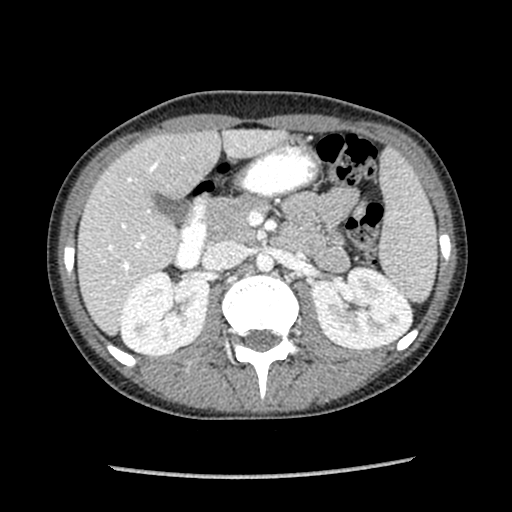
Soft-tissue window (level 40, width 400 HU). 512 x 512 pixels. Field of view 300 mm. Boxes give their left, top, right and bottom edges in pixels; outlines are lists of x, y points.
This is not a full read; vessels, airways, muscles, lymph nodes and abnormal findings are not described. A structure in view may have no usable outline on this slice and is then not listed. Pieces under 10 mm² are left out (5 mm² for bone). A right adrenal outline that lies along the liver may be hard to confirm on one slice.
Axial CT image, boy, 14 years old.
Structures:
[{"structure": "liver", "location": ["outline (198, 130) (213, 130) (217, 135) (217, 160) (180, 197) (158, 190) (149, 192) (153, 206) (175, 229) (173, 256) (169, 263) (143, 275) (130, 287) (123, 301) (117, 329) (111, 335) (101, 329) (89, 313) (78, 276) (78, 235) (90, 192) (118, 157) (148, 136)", "left=223, top=130, right=287, bottom=157"]},
{"structure": "right kidney", "location": ["outline (155, 272) (163, 272) (174, 281) (196, 275) (208, 286) (207, 308) (200, 334) (192, 342) (168, 354) (135, 351) (123, 342) (120, 333) (120, 323) (130, 291) (141, 279)"]},
{"structure": "gallbladder", "location": ["left=150, top=192, right=191, bottom=223"]},
{"structure": "duodenum", "location": ["outline (202, 196) (211, 196) (212, 198) (205, 214) (205, 246) (198, 263) (192, 269) (180, 269) (174, 265) (178, 230) (190, 219) (194, 209) (194, 200)"]},
{"structure": "large bowel", "location": ["left=193, top=179, right=215, bottom=195", "left=216, top=161, right=231, bottom=173", "outline (332, 131) (357, 132) (370, 139) (378, 147) (376, 182) (374, 184) (362, 179) (353, 187) (345, 187) (331, 179) (331, 167) (320, 158) (314, 144) (322, 135)", "outline (372, 199) (381, 204) (383, 207) (383, 215) (376, 238) (377, 259) (375, 263) (370, 264) (362, 260) (356, 248) (344, 231) (343, 224) (346, 219) (357, 215) (363, 206)"]},
{"structure": "pancreas", "location": ["left=208, top=195, right=268, bottom=246"]},
{"structure": "stomach", "location": ["outline (292, 136) (302, 138) (319, 162) (319, 172) (313, 181) (294, 191) (274, 196) (255, 195) (243, 190) (237, 184) (236, 177) (246, 166)"]},
{"structure": "vertebral canal", "location": ["left=244, top=329, right=279, bottom=352"]},
{"structure": "small bowel", "location": ["outline (335, 187) (359, 191) (356, 204) (337, 226) (350, 261) (347, 272) (328, 273) (303, 253) (288, 251) (268, 243) (275, 229) (285, 219) (279, 206) (284, 197) (305, 191) (321, 194)"]},
{"structure": "left kidney", "location": ["outline (354, 268) (364, 268) (384, 276) (406, 299) (412, 322) (396, 339) (374, 347) (352, 348) (336, 343) (322, 328) (312, 289) (320, 282) (347, 282)"]},
{"structure": "spleen", "location": ["outline (387, 147) (395, 150) (416, 176) (435, 221) (435, 276) (429, 295) (421, 302) (403, 293) (381, 264) (385, 203) (379, 170)"]},
{"structure": "bone", "location": ["left=64, top=247, right=73, bottom=270", "left=108, top=346, right=135, bottom=366", "outline (248, 276) (279, 279) (292, 292) (298, 305) (296, 318) (285, 335) (294, 349) (289, 351) (284, 359) (274, 360) (269, 365) (263, 396) (260, 394) (254, 366) (237, 359) (236, 346) (264, 352) (278, 345) (284, 339) (284, 335) (268, 328) (249, 329) (244, 335) (232, 331) (223, 307) (225, 296) (232, 286)", "left=397, top=330, right=417, bottom=349", "left=440, top=235, right=450, bottom=258"]},
{"structure": "body surface (skin)", "location": ["outline (209, 90) (296, 91) (345, 100) (407, 124) (426, 139) (442, 160) (457, 192) (465, 223) (465, 280) (455, 309) (438, 340) (418, 366) (395, 385) (349, 407) (312, 417) (191, 419) (157, 411) (124, 396) (97, 374) (74, 344) (56, 309) (46, 262) (50, 215) (64, 179) (77, 160) (118, 125) (166, 100)"]}]